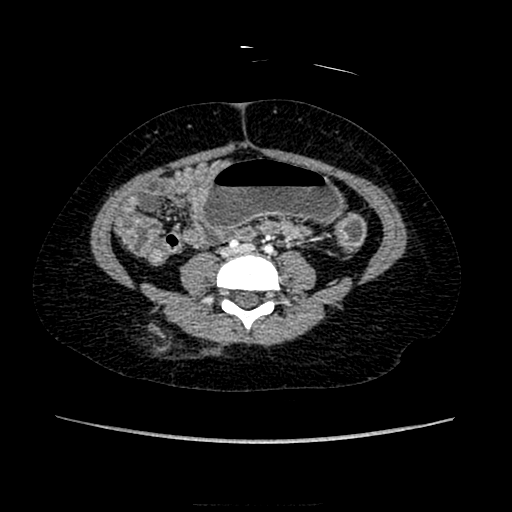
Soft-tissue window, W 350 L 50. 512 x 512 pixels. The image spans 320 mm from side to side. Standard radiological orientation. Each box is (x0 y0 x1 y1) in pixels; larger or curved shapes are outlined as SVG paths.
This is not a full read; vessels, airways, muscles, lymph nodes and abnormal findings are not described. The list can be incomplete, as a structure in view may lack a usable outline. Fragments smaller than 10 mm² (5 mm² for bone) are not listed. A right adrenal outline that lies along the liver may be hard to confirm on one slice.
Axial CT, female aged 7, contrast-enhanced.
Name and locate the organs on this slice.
Small intestine: outline M218 159L228 161L218 168L203 194L198 212V221L203 229L209 232H226L260 222L286 220L304 225L310 232L304 235L261 233L246 241L233 239L206 248H195L185 243L161 265L150 263L147 258L161 237L170 232H181L192 225L190 208L183 198L166 196L157 210L146 211L130 207L128 197L153 178L167 177L184 167Z
Large intestine: (114 206 161 257); outline M247 158L277 159L315 170L341 194V210L327 221L265 214L231 229L205 227L200 212L213 178L228 164Z; (334 213 366 250)
Bones: (217 255 279 290); outline M224 300L232 302L245 311L253 310L262 304L270 301L273 304V309L268 314H264L257 317L247 328L235 314L228 313L222 308L221 305Z
Skin surface: outline M272 98L313 104L354 122L386 145L415 176L443 216L459 257V296L445 326L435 335L411 345L390 371L372 381L338 389L252 393L180 389L127 378L98 365L54 338L40 321L34 306V266L52 223L97 162L139 125L173 108L201 102H246Z